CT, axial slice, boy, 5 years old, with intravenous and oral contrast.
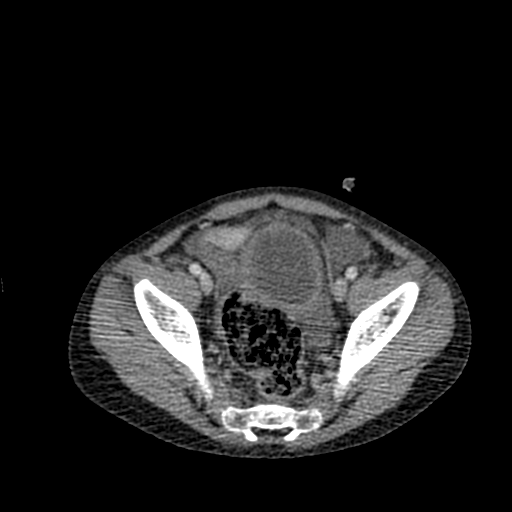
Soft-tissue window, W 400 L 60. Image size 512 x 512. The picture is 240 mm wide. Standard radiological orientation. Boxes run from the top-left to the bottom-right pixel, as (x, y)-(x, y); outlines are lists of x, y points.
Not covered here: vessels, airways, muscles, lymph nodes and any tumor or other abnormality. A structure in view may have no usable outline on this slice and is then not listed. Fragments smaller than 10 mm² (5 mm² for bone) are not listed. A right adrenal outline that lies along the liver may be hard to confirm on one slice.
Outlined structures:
[{"structure": "small intestine", "location": ["(207, 222)-(248, 252)", "(324, 222)-(370, 266)"]},
{"structure": "large intestine", "location": ["outline (234, 288) (247, 290) (280, 306) (300, 321) (305, 337) (307, 386) (296, 400) (279, 402) (264, 397) (258, 392) (254, 380) (235, 369) (226, 357) (216, 335) (214, 319) (220, 298)"]},
{"structure": "urinary bladder", "location": ["outline (272, 226) (288, 226) (300, 230) (311, 239) (317, 250) (321, 264) (321, 281) (317, 293) (307, 303) (287, 305) (270, 301) (253, 290) (244, 278) (243, 260) (248, 246) (258, 233)"]},
{"structure": "bones", "location": ["outline (143, 279) (147, 279) (160, 291) (178, 302) (193, 318) (202, 352) (203, 372) (207, 387) (211, 391) (210, 397) (207, 397) (208, 393) (202, 388) (193, 372) (174, 357) (152, 335) (144, 323) (134, 295) (134, 287)", "(222, 404)-(321, 441)", "outline (406, 282) (414, 282) (418, 287) (418, 292) (412, 310) (402, 326) (381, 350) (353, 375) (354, 379) (351, 379) (343, 388) (337, 387) (341, 354) (352, 323) (362, 311)"]},
{"structure": "skin surface", "location": ["outline (259, 186) (309, 188) (328, 192) (346, 206) (359, 207) (432, 252) (458, 283) (471, 324) (471, 343) (465, 366) (439, 398) (386, 435) (347, 449) (297, 458) (262, 459) (211, 454) (168, 443) (124, 422) (89, 400) (74, 382) (68, 362) (70, 327) (84, 288) (100, 265) (138, 235) (199, 202) (234, 190)"]}]